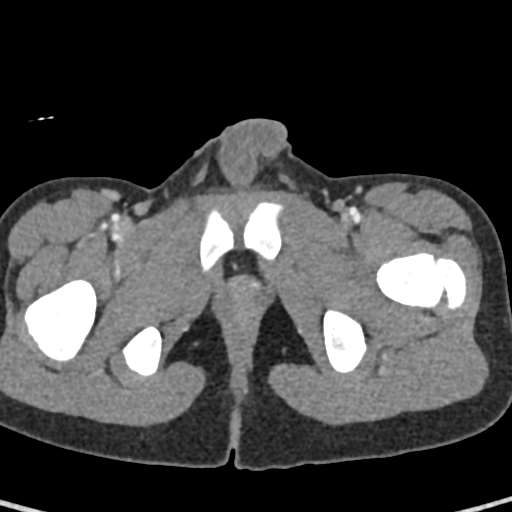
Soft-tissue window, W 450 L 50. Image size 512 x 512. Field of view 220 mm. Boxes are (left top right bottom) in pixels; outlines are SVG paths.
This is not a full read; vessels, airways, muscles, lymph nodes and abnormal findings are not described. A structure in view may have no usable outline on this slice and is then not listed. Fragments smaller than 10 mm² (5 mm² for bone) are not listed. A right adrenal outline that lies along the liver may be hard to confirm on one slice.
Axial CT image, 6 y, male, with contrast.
Outlined structures:
Rectum: (231 308 253 333). The prostate is at (226 274 260 305); 1.6 cm². The right proximal femur is at outline M75 281H84L93 289L94 316L76 352L69 358L59 359L48 355L30 333L26 312L40 298Z; 7.2 cm². Left proximal femur at outline M418 254L431 255L435 263L440 259H447L458 266L465 283V295L458 306H448L449 299L445 288L433 305L402 303L382 290L377 278L380 267L392 260Z; 6.7 cm². Other bones: (123 326 161 375); (200 210 233 270); (244 202 281 259); (323 310 366 372). Skin surface: outline M249 119L277 123L303 159L330 174L428 176L456 186L482 208L495 229L510 268L507 272L511 303L510 412L476 435L434 449L379 459L276 470L129 463L63 449L1 429V209L29 189L59 178L101 176L139 184L155 183L218 133Z.